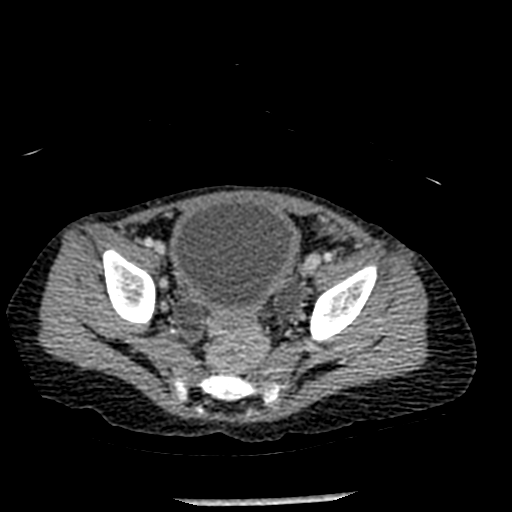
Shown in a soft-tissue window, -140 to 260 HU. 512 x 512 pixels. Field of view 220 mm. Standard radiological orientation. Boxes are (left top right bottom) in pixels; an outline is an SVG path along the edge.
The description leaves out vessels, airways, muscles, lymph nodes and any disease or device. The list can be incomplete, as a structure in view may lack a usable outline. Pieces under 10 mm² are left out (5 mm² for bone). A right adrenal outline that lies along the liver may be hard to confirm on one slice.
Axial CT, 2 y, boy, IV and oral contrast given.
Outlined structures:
[{"structure": "large intestine", "location": ["(206 314 259 337)", "(311 222 346 241)"]},
{"structure": "urinary bladder", "location": ["outline M230 195L254 196L277 206L296 224L297 245L287 278L258 310L221 315L200 305L183 289L170 264L169 242L176 221L188 208Z"]},
{"structure": "rectum", "location": ["(205 329 270 374)"]},
{"structure": "skeleton", "location": ["outline M108 250H113L126 261L143 270L151 278L154 285V307L150 318L146 322H131L123 318L114 308L107 290L103 264V255Z", "(176 381 185 398)", "(200 375 254 398)", "(265 385 278 402)", "outline M369 266L375 268L376 277L359 313L338 333L326 339H314L310 329L311 317L319 297Z"]},
{"structure": "outer skin contour", "location": ["outline M215 185L283 186L315 194L381 227L420 254L445 282L471 330L475 368L466 388L453 400L418 413L359 423L328 433L290 436L260 443L215 435L166 437L137 433L44 394L24 363L8 314L14 291L42 249L63 228L84 216Z"]}]